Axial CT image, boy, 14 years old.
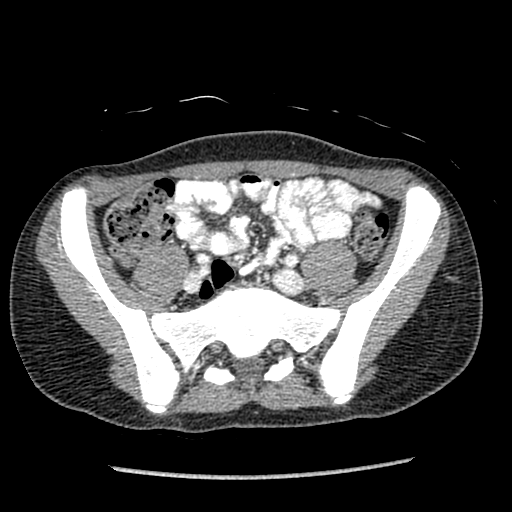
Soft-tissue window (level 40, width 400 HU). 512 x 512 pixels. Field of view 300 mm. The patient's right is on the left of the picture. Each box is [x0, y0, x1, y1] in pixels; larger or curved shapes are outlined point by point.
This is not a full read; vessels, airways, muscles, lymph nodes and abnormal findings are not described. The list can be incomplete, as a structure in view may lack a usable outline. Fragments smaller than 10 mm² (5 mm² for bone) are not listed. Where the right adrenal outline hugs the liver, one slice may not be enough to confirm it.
Structures:
Small intestine: outline 248,173 283,182 304,177 338,178 361,191 375,194 381,205 357,209 344,239 319,241 305,249 286,244 273,265 244,275 240,275 240,267 263,250 276,234 268,216 247,197 236,198 221,215 200,210 203,220 212,229 226,232 234,213 248,214 251,218 247,229 249,246 245,250 214,254 203,249 193,250 182,239 174,239 160,243 140,256 135,252 134,244 142,231 176,229 181,224 180,216 172,207 179,180 219,180 227,184. Large intestine: outline 160,176 169,176 175,182 175,195 165,208 176,215 179,222 175,227 139,230 130,248 133,261 129,265 124,265 107,250 103,228 104,212 117,198 148,180; outline 215,257 222,258 232,265 236,270 237,275 228,285 211,299 207,301 201,301 198,298 198,288 202,279 210,273 211,261; outline 361,209 382,210 386,211 390,216 390,228 387,239 378,254 371,261 367,261 363,258 352,242 355,215. Skeleton: outline 81,188 86,196 86,225 91,248 104,281 118,301 127,307 141,309 148,319 165,312 194,310 239,288 257,288 268,289 310,308 338,310 340,318 336,326 305,351 297,351 285,339 274,338 256,354 239,357 223,341 214,340 200,350 186,370 170,343 153,331 155,340 178,373 178,381 165,409 162,412 150,410 146,406 148,402 143,399 136,364 120,324 104,301 97,299 100,295 88,287 92,285 71,262 63,245 58,245 62,243 61,205 64,195; outline 210,367 219,370 227,370 234,378 222,384 216,384 208,381 204,377 204,374 206,370; outline 289,357 292,359 293,367 287,375 275,381 264,378 264,375 272,366 278,364 281,360; outline 417,186 425,189 439,204 439,214 431,239 428,240 430,242 378,308 361,346 350,397 342,403 336,403 324,389 319,371 322,361 338,336 348,308 370,294 388,272 404,224 406,194. Outer skin contour at outline 254,130 298,132 362,154 407,160 426,169 445,185 469,227 481,277 481,330 466,367 440,390 400,412 313,427 240,428 203,433 136,430 67,409 48,398 26,368 12,333 9,314 10,274 16,244 25,223 44,195 61,178 79,168 132,160 201,136.